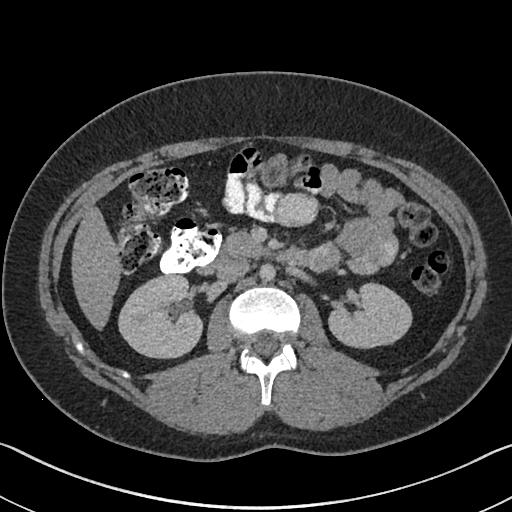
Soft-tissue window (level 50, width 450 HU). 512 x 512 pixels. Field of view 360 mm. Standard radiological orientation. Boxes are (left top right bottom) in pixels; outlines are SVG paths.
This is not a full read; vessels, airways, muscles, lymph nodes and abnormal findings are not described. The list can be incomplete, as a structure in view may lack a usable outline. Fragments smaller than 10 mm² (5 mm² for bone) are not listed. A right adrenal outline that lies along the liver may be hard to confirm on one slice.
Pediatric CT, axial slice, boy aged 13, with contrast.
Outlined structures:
Vertebral canal at (255 334 277 357). Liver: outline M92 205L98 207L105 220L120 267L109 318L102 331H97L82 312L74 293L71 273L76 232Z. The pancreas is at (225 233 269 258). The duodenum is at outline M222 243H224L227 246L231 254L239 256V259L234 262H227L223 264L214 273L208 275H201L196 268L211 264L220 252Z; (261 249 308 266). The small bowel is at outline M248 145L258 150L248 161L243 181L258 182L268 190L284 192L291 187L296 176H304L312 166L324 163H332L342 169L355 168L362 175L375 177L384 186L398 190L403 198L389 213L395 221L393 232L398 240V252L392 264L375 275H359L348 268L347 253L341 248L342 262L337 270L318 274L311 269L308 251L312 247L335 239L347 220L368 215L364 206L347 201L337 192L329 199L316 193L320 203L318 214L310 224L302 227L262 222L244 213L230 214L221 203L225 196L228 162L235 152Z. The large bowel is at outline M165 166L182 168L192 193L148 225L165 238L174 222L181 216H187L198 226L218 227L223 235L219 248L210 263L197 265L187 273L162 272L160 258L157 257L143 263L130 275H123L116 235L123 207L132 199L128 179L136 172Z; (245 152 314 189); (396 197 439 247); (409 249 450 296). The right kidney is at outline M163 275H180L188 282L185 296L168 306L167 321L175 324L181 313L192 311L202 322L197 343L187 353L176 358H155L140 354L130 346L118 328V315L131 294L142 284Z. Left kidney at outline M365 283H378L390 288L407 303L411 310L410 327L399 339L389 345H376L368 349L353 348L338 341L328 325V318L333 310L344 308L353 312L364 309L359 290Z. Bone: outline M254 288H274L288 295L294 301L299 313L297 330L277 332L263 328L247 333L234 327L229 317L232 303L241 294Z; outline M288 344L292 349L295 357V366L290 367L289 369H283L275 375L271 385L269 403L264 404L262 403V388L260 379L255 373H250L242 367V352L246 349L247 351L244 354L245 356L255 357L267 366L273 358L283 352V347Z. Body surface (skin) at outline M264 70L330 76L391 94L434 118L476 156L511 212L510 351L480 391L448 419L403 441L361 453L317 455L274 447L231 459L202 462L162 457L113 443L81 426L55 406L32 381L14 352L1 318L0 284L1 257L16 212L32 181L55 150L79 128L112 106L178 80Z.